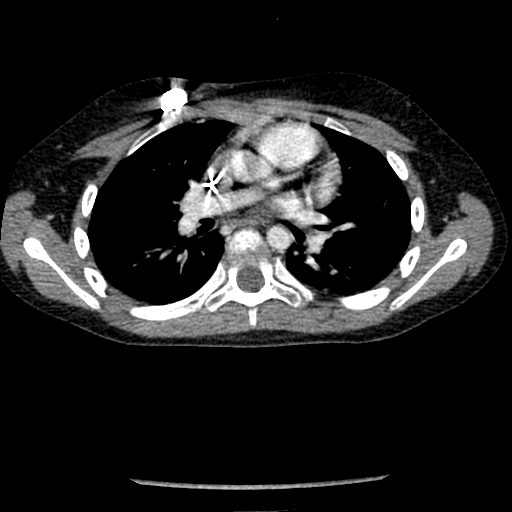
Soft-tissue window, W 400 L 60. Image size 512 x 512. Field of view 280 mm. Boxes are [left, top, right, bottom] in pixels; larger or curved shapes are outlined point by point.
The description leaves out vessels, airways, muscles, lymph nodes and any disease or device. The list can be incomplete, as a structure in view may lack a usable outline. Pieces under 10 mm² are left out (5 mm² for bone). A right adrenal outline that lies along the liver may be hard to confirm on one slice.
CT, axial slice, girl, 9 years old.
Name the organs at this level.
Vertebral canal, right lung, left lung, heart, thymus and esophagus.
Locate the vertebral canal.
Outline 244,268 254,268 260,273 261,284 258,288 247,291 242,289 238,285 237,275.
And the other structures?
Right lung: outline 214,120 228,122 231,127 207,158 201,174 187,177 186,189 171,201 178,213 169,221 175,225 177,241 144,249 140,252 143,257 130,266 135,268 155,254 156,263 175,255 173,264 178,267 180,278 190,253 196,250 197,242 216,232 223,243 213,270 194,289 183,284 177,288 167,287 157,295 148,291 141,295 118,286 100,268 90,242 88,229 98,193 116,167 153,138 177,126
Left lung: [288, 256, 296, 268]; outline 326,128 377,152 397,177 409,204 409,236 405,248 382,277 369,282 352,273 353,268 346,261 336,261 323,255 325,248 338,247 327,243 337,234 363,228 353,219 346,217 339,222 327,213 328,207 343,195 344,166 338,152 321,131
Heart: outline 294,121 309,125 333,150 340,170 339,187 334,197 322,208 297,216 241,213 219,204 210,192 209,175 221,150 262,127
Thymus: outline 268,119 274,120 252,129 233,139 234,136 245,127
Esophagus: [228, 218, 258, 227]
Bone: outline 30,237 35,238 39,241 46,253 55,264 78,287 92,296 97,301 98,307 92,307 86,303 73,291 61,276 47,262 37,258 33,258 28,254 23,246 23,243 27,238; outline 78,227 87,236 89,244 88,250 83,257 81,257 77,252 74,243 74,232; [82, 185, 97, 216]; outline 85,268 95,270 103,278 105,282 105,287 103,291 105,296 99,295 91,287 84,274; outline 158,124 161,130 129,153 129,147 132,143 145,131 155,127; outline 261,262 271,265 272,277 278,283 291,288 299,295 297,305 270,297 253,306 228,300 212,311 207,311 202,304 193,311 165,320 149,320 131,313 133,308 172,304 191,296 211,278 219,264 222,265 225,275 219,285 211,292 213,294 227,283 228,271 233,267 237,268 237,286 244,292 258,292 265,284 260,268; outline 244,230 256,233 259,237 259,242 253,249 250,247 247,247 244,250 232,249 230,247 230,243 235,235; [249, 309, 256, 324]; outline 277,259 279,259 279,261 289,274 311,293 310,299 307,298 297,287 281,280 277,276; [325, 118, 350, 134]; outline 382,287 385,287 389,290 387,295 381,301 371,307 365,309 352,309 347,307 342,302 343,298 354,296; [387, 151, 407, 179]; outline 458,238 462,239 466,243 465,251 456,259 442,264 401,305 397,307 395,304 393,305 392,303 398,297 417,283 440,260 449,245; outline 416,246 419,248 419,255 417,261 409,274 403,277 400,269 400,262 403,257; outline 416,198 419,198 421,200 424,209 423,223 418,231 414,229 411,222 411,205
Body surface (skin): outline 325,71 361,74 399,90 451,136 487,178 508,225 510,244 494,275 465,302 404,333 365,343 277,347 142,346 112,341 52,317 32,307 1,283 1,211 20,160 34,145 102,94 130,82 151,78 242,82